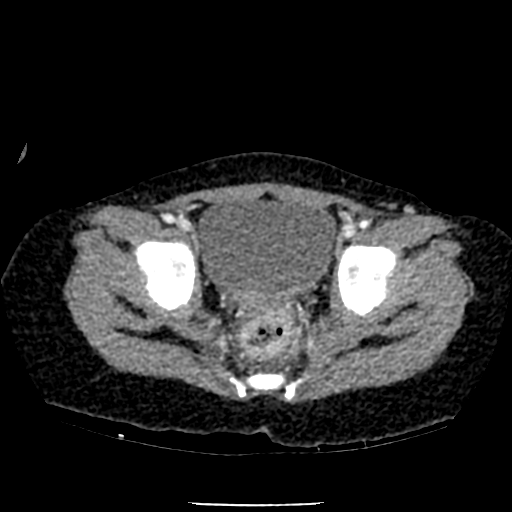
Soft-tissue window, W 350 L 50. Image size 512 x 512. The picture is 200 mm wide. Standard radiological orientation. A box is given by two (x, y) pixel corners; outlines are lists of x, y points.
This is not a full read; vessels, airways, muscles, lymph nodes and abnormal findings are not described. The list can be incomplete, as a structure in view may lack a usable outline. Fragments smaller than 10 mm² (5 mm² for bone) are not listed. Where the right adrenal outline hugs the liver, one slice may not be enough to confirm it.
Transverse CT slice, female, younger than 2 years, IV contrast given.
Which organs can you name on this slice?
Urinary bladder and rectum.
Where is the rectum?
Outline (279, 305) (288, 306) (297, 314) (299, 318) (297, 334) (292, 342) (275, 357) (260, 363) (254, 362) (242, 350) (238, 339) (238, 332) (241, 326) (249, 319).
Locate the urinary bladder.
Outline (250, 200) (308, 204) (331, 213) (335, 224) (333, 245) (329, 262) (320, 278) (294, 291) (267, 298) (237, 297) (223, 292) (214, 284) (202, 260) (200, 217) (212, 206).
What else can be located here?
- Skeleton: outline (152, 241) (181, 243) (187, 247) (193, 257) (194, 281) (189, 299) (186, 303) (172, 309) (159, 305) (150, 296) (146, 287) (148, 277) (138, 263) (137, 249) (142, 244); (230, 378)-(245, 396); (248, 374)-(283, 389); (285, 383)-(296, 398); outline (351, 246) (383, 247) (395, 256) (393, 268) (389, 272) (390, 274) (385, 277) (385, 297) (363, 315) (349, 309) (344, 304) (338, 285) (340, 261) (345, 251)
- Outer skin contour: outline (249, 151) (285, 153) (320, 160) (404, 190) (438, 209) (476, 216) (510, 232) (511, 271) (507, 298) (510, 307) (481, 375) (452, 415) (434, 425) (377, 441) (291, 447) (249, 435) (193, 435) (141, 430) (69, 411) (51, 402) (40, 391) (26, 367) (1, 306) (1, 302) (5, 302) (1, 267) (25, 232) (41, 217) (59, 208) (106, 196) (190, 164)